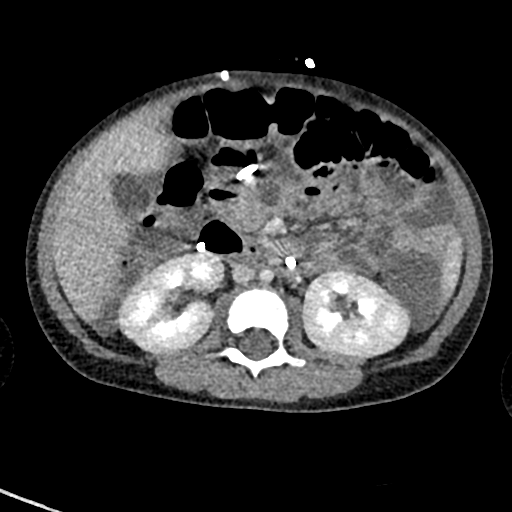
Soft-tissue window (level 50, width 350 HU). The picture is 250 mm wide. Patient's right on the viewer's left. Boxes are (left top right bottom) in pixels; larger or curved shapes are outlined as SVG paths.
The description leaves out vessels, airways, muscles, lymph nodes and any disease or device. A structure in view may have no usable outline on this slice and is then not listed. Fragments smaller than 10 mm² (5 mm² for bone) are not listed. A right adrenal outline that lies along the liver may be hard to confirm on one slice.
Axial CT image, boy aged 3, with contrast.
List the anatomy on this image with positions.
[{"structure": "spinal canal", "location": ["(239 330 272 359)"]},
{"structure": "liver", "location": ["outline M163 103L170 106L167 125L171 140V148L164 160L148 174L119 168L107 177V198L115 212L128 223L129 233L111 269L98 317L90 322L68 300L56 271L54 229L58 209L72 177L91 150L130 117Z"], "area": "27.9 cm²"},
{"structure": "gallbladder", "location": ["(108 170 153 218)"], "area": "4.2 cm²"},
{"structure": "spleen", "location": ["(441 234 461 300)"], "area": "2.3 cm²"},
{"structure": "duodenum", "location": ["outline M212 216H218L225 220L243 239L254 244L285 240L301 242L305 248L304 272L296 277H282L268 264L258 259L226 258L197 251L194 248V241L198 229L204 221Z"], "area": "7.8 cm²"},
{"structure": "small intestine", "location": ["outline M349 105L369 108L408 130L430 156L435 174L453 191L458 224L440 257L393 242L383 249L373 275L346 268L311 271L304 236L316 232L351 238L367 223L366 211L356 207L312 220L275 215L256 229L244 231L211 210L207 198L209 179L206 168L215 149L254 146L278 137L290 138L298 135L310 119L338 112Z"], "area": "62.0 cm²"},
{"structure": "large intestine", "location": ["outline M285 84L333 95L346 105L309 118L294 135H277L245 145L209 139L189 143L185 151L200 166L206 179L202 196L204 218L193 236L192 246L148 270L124 296L115 330L101 336L94 324L102 312L112 272L130 235L132 223L154 207L156 193L150 176L173 148L170 118L176 102L211 86L236 88L251 85L269 94Z", "outline M388 245L418 250L434 256L439 261L440 313L436 321L427 329L419 332L413 330L407 311L384 283L383 254Z"], "area": "45.9 cm²"},
{"structure": "right kidney", "location": ["outline M189 254L218 259L223 266V276L210 287L192 282L174 287L163 298L162 310L168 319H174L183 313L187 304L198 300L211 308V321L203 334L189 345L170 351L146 350L120 327L121 307L131 290L149 272L164 262Z"], "area": "14.9 cm²"},
{"structure": "left kidney", "location": ["outline M332 271L362 276L400 304L407 316L408 328L397 345L375 355L354 357L330 352L310 339L303 319L305 296L315 278Z"], "area": "16.8 cm²"},
{"structure": "bones", "location": ["outline M280 347L289 356L302 361V363L300 365H294L289 362H284L278 365L264 367L257 373H253L247 366L233 361L224 354V351L228 348H234L248 359L259 361L272 354Z", "(228 290 287 339)"]},
{"structure": "skin surface", "location": ["outline M1 324L9 331L13 342V362L8 375L2 381L1 377L5 373L10 360V343L6 333L1 328Z", "outline M222 70H271L324 76L376 94L430 130L463 167L485 211L491 234L493 269L487 302L475 333L459 360L437 382L401 399L340 411L282 413L209 407L99 383L71 367L50 344L36 318L26 284L28 230L48 177L82 136L125 102L169 82Z", "(500 359 511 409)"]}]